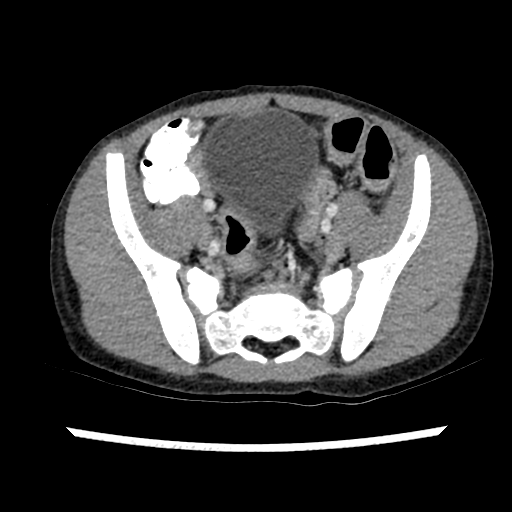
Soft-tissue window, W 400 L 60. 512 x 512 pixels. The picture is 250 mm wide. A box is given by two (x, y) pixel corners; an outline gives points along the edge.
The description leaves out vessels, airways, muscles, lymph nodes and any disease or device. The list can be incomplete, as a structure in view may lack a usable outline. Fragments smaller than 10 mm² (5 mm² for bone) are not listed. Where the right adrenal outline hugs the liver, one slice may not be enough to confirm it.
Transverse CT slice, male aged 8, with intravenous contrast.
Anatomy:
- Small intestine: outline (179, 117) (197, 118) (204, 124) (199, 138) (199, 160) (214, 196) (192, 194) (168, 204) (154, 204) (147, 200) (142, 190) (140, 159) (152, 134) (162, 125)
- Urinary bladder: outline (262, 108) (280, 108) (300, 117) (312, 130) (319, 147) (313, 175) (291, 211) (285, 230) (272, 237) (262, 235) (251, 221) (220, 197) (206, 174) (201, 158) (203, 142) (218, 119)
- Large intestine: (218, 205)-(262, 279); outline (322, 164) (331, 170) (338, 188) (338, 193) (335, 197) (328, 199) (323, 204) (315, 238) (310, 241) (302, 241) (298, 238) (295, 231) (294, 221) (296, 213) (317, 169); outline (346, 115) (360, 115) (385, 128) (397, 158) (396, 172) (387, 189) (380, 192) (369, 191) (355, 165) (341, 166) (327, 158) (323, 144) (323, 128) (328, 121)
- Bones: outline (108, 153) (120, 153) (123, 156) (128, 201) (144, 241) (154, 251) (180, 265) (175, 277) (195, 322) (199, 345) (196, 363) (183, 359) (169, 344) (145, 280) (114, 229) (107, 197); outline (194, 267) (217, 279) (219, 292) (215, 310) (225, 313) (250, 296) (272, 293) (288, 294) (309, 310) (323, 312) (320, 282) (325, 276) (345, 268) (352, 273) (352, 289) (345, 305) (331, 315) (333, 338) (321, 354) (305, 351) (291, 361) (277, 363) (274, 360) (277, 357) (300, 346) (295, 336) (286, 335) (267, 341) (246, 335) (240, 342) (241, 346) (265, 358) (262, 363) (247, 360) (234, 351) (221, 354) (212, 348) (204, 326) (209, 314) (203, 314) (188, 296) (186, 273); outline (422, 154) (430, 168) (430, 214) (426, 230) (394, 282) (374, 336) (357, 356) (346, 360) (341, 353) (344, 321) (354, 304) (355, 293) (363, 277) (363, 272) (357, 265) (387, 253) (399, 239) (411, 207) (414, 162)
- Skin surface: outline (246, 85) (310, 85) (345, 94) (422, 129) (456, 158) (485, 209) (493, 251) (493, 280) (481, 326) (468, 349) (455, 362) (405, 385) (355, 398) (309, 394) (215, 396) (179, 393) (138, 383) (98, 369) (74, 353) (54, 308) (49, 254) (54, 212) (78, 164) (104, 136) (156, 108) (195, 92)